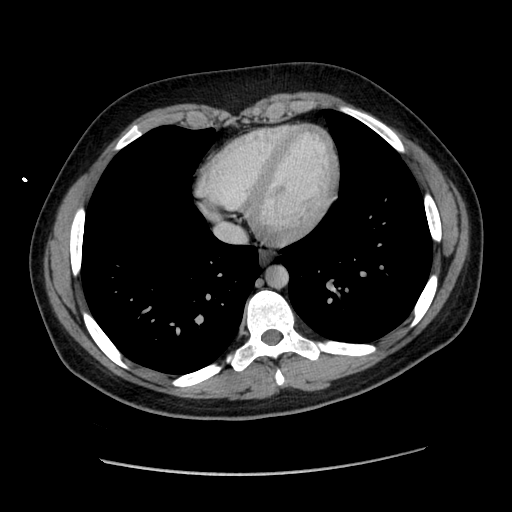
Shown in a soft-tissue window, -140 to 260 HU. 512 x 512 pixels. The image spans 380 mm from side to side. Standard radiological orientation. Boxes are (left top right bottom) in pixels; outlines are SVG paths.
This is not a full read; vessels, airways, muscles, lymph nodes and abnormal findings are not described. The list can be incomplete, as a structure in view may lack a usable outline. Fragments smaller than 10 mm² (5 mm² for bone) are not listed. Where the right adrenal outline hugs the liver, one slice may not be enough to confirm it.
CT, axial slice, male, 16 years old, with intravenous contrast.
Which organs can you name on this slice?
Spinal canal, right lung, left lung, heart and esophagus.
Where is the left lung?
Outline M326 110L340 112L364 124L399 155L419 189L431 239L429 273L411 310L398 325L370 341H340L313 329L296 312L290 300V273L280 260L281 250L309 234L331 213L338 200L340 155L324 115Z with a hole M381 263L389 274L387 276L377 268Z with a hole M361 269L368 273L366 278L358 275Z with a hole M330 277L336 280V286L350 289L347 294L342 292L341 304L325 287V281Z with a hole M330 295L334 300L328 304L325 300Z.
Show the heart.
Outline M296 120L322 126L334 141L340 173L337 195L330 209L309 232L282 247L267 248L221 240L200 216L192 196L193 179L202 160L218 141L231 132Z.
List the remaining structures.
Spinal canal: (262 329 279 344)
Right lung: outline M161 126H178L187 130L211 128L215 131L212 143L191 174V199L220 242L256 248L259 266V274L245 298L241 320L228 345L210 363L187 373L159 371L125 355L92 314L82 284L84 226L94 190L108 165L123 148Z with a hole M148 305L152 309L138 320L139 313Z with a hole M199 313L204 316V321L198 328L193 319Z with a hole M171 321L181 329L178 336L168 324Z
Esophagus: (260 251 271 263)
Skeleton: (70 210 84 273); outline M84 315L89 316L113 344L119 354L120 361L125 365V367L115 363L102 351L90 334L84 320Z; outline M134 126L137 127V130L140 132V134L122 147L117 148L116 146L118 142Z; outline M208 366L217 367L219 368V370L207 379L191 386H177L174 383L180 377Z; outline M265 290L278 294L285 301L293 318L292 328L302 338L326 345L329 342L365 344L372 346L373 351L361 356L321 351L314 360L295 351H284L274 356H258L244 369L235 370L232 360L236 351L246 344L251 336L248 327V304L257 293Z with a hole M270 328L278 329L284 336L276 345H268L260 339L261 334Z; (275 370 284 384); outline M342 108H348L365 114L383 124L397 136L401 142L403 149L399 150L395 148L378 132L357 117L344 111Z; outline M433 276L436 278V288L432 300L425 313L415 324L412 325L416 316L415 306L424 288Z; (425 196 441 239)
Outer skin contour: outline M284 62L331 64L364 76L413 112L459 163L475 191L483 226L481 276L471 315L449 343L398 376L359 395L300 413L210 421L159 415L117 401L79 378L64 364L52 344L34 296L30 278V245L50 189L89 125L124 94L174 76Z